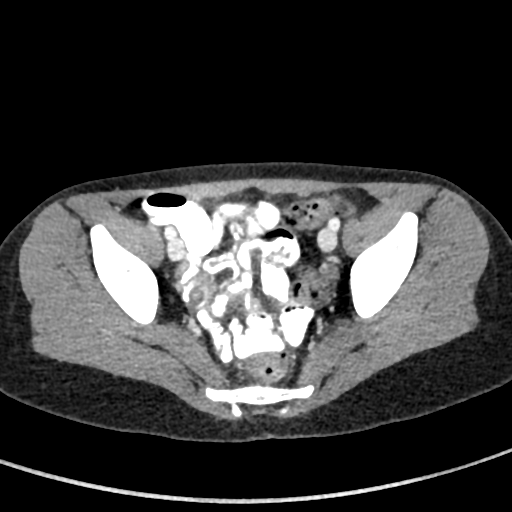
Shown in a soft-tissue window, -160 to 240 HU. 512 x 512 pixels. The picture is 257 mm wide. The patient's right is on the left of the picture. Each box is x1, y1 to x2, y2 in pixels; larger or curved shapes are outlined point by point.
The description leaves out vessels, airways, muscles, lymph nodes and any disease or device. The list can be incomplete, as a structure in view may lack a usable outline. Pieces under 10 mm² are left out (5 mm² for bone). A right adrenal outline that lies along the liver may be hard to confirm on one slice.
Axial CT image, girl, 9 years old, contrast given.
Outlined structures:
| Label | Position |
|---|---|
| Small bowel | outline [153, 191, 182, 194, 208, 213, 224, 202, 238, 200, 269, 200, 281, 208, 279, 222, 298, 235, 300, 246, 297, 262, 285, 270, 289, 281, 287, 299, 314, 310, 298, 347, 257, 350, 227, 363, 220, 359, 208, 330, 188, 309, 174, 281, 176, 269, 187, 251, 183, 239, 173, 224, 155, 224, 142, 210, 142, 198]; area 44.3 cm² |
| Large bowel | x1=244 y1=351 x2=288 y2=364; x1=281 y1=191 x2=356 y2=230; x1=287 y1=261 x2=339 y2=308; area 10.9 cm² |
| Rectum | x1=247 y1=357 x2=287 y2=384; area 2.2 cm² |
| Bone | outline [97, 224, 101, 224, 118, 244, 144, 262, 155, 276, 158, 302, 155, 315, 149, 323, 142, 324, 128, 315, 101, 282, 94, 264, 90, 236, 91, 229]; outline [309, 385, 313, 387, 313, 390, 310, 395, 305, 398, 292, 397, 272, 403, 261, 404, 237, 401, 235, 404, 241, 412, 238, 416, 234, 415, 232, 412, 232, 404, 230, 402, 214, 401, 206, 395, 207, 388, 215, 390, 234, 390, 238, 388, 260, 386, 292, 390]; outline [406, 212, 413, 213, 417, 218, 417, 241, 413, 261, 407, 275, 387, 303, 373, 315, 363, 318, 353, 303, 350, 284, 352, 266, 357, 257, 384, 237] |
| Body surface (skin) | outline [239, 161, 314, 161, 412, 170, 448, 180, 475, 198, 510, 232, 511, 237, 510, 384, 422, 417, 366, 431, 310, 439, 242, 443, 182, 441, 103, 429, 46, 413, 1, 395, 1, 237, 41, 202, 81, 182, 176, 166] |